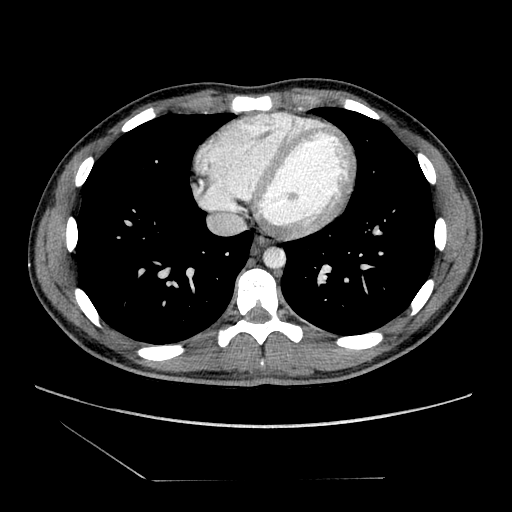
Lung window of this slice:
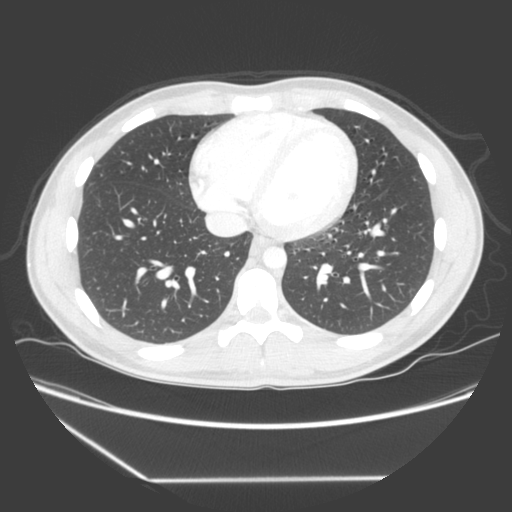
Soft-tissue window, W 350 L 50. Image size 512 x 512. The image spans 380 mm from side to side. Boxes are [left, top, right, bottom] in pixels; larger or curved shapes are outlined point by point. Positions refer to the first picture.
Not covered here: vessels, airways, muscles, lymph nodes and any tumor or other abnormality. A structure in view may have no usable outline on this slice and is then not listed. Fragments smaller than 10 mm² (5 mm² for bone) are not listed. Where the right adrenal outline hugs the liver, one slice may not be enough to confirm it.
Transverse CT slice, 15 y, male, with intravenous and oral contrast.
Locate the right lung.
Outline 167,114 231,116 197,144 189,163 189,188 197,207 205,213 205,226 212,234 229,238 250,232 252,237 247,258 235,276 231,297 220,315 184,339 152,343 119,331 101,316 80,283 76,247 82,188 94,165 127,132 with a hole 125,219 134,225 129,228 123,222 with a hole 153,259 172,267 169,278 174,279 179,288 168,288 165,281 155,275 161,268 151,262 with a hole 190,265 196,270 194,294 185,276 185,269 with a hole 140,267 146,271 137,281 135,276.
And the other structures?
Heart: outline 272,111 320,118 344,134 355,157 347,199 330,223 297,239 274,238 250,223 235,235 216,234 209,229 207,212 196,201 192,191 196,154 214,131 231,120 244,114
Spinal canal: outline 257,306 265,309 268,313 268,318 263,323 252,323 247,321 246,319 247,312 251,308
Esophagus: outline 256,238 264,238 269,241 266,247 259,252 254,252 252,250 253,242
Left lung: outline 317,108 349,110 384,125 415,157 429,188 434,222 429,272 402,311 363,333 335,333 315,325 299,315 282,292 287,259 285,243 329,228 343,214 356,186 356,150 338,126 314,111 with a hole 377,223 384,233 382,236 363,232 with a hole 323,263 331,265 332,272 326,283 318,287 315,278 with a hole 361,263 376,266 364,272 368,295 363,291 359,277 358,266
Bones: outline 70,218 72,218 75,221 77,228 77,240 71,250 67,248 66,244 66,226; outline 90,157 93,160 91,168 85,180 80,185 76,185 75,178 79,167 86,159; outline 77,289 81,290 87,296 94,307 98,317 98,325 96,325 79,306 75,297 75,291; outline 150,108 152,109 154,114 153,117 126,131 122,129 124,124 128,120; outline 168,345 177,345 181,348 182,351 178,355 165,360 149,360 139,354 139,351 146,347; outline 255,268 264,270 273,278 277,297 275,316 281,322 298,326 301,329 302,335 299,341 295,342 283,332 276,330 270,332 261,343 247,332 238,332 226,345 221,346 219,344 220,331 234,326 240,320 262,324 273,317 258,299 255,305 244,314 238,308 239,279 245,272; outline 264,96 267,96 270,99 271,106 269,109 252,109 236,111 232,107 232,102 236,97 260,98; outline 374,332 378,333 381,336 381,339 371,347 357,350 345,348 338,344 338,340 340,338; outline 346,100 353,100 364,105 376,113 378,117 370,117 359,111 346,108; outline 429,280 431,280 433,283 432,290 424,304 413,314 412,301 422,286; outline 419,154 425,156 429,160 434,169 436,177 433,183 426,178 420,166 418,160; outline 439,219 442,219 446,225 446,242 442,249 440,249 436,245 434,240 434,230 436,222
Skin surface: outline 294,78 348,82 388,100 430,130 461,168 479,207 481,251 471,281 450,315 424,341 385,365 342,381 304,387 268,385 238,389 156,381 115,369 76,344 41,304 28,271 32,220 50,177 66,153 112,113 156,90 196,82 259,86